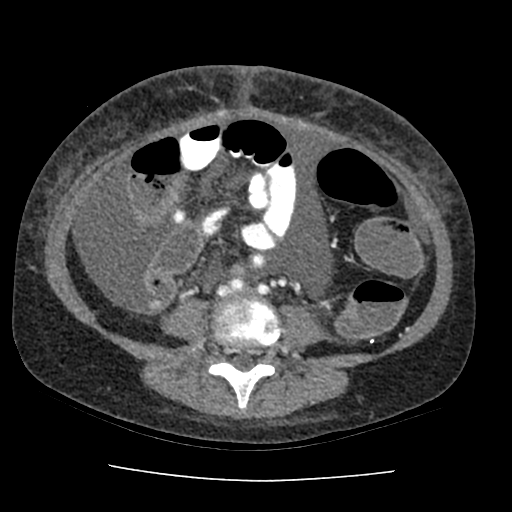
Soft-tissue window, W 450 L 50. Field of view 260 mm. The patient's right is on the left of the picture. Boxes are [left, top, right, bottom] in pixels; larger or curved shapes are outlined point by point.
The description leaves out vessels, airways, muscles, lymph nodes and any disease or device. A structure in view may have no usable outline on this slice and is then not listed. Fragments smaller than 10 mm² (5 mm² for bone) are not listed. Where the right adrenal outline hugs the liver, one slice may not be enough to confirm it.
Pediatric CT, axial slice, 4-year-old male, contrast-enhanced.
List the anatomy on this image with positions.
- Small intestine: [171, 208, 187, 222]; outline 239,118 266,119 284,134 295,163 295,205 283,239 265,251 267,264 249,273 232,275 230,266 252,249 242,237 242,228 257,222 266,211 264,208 256,209 248,202 248,184 252,175 261,168 243,155 234,158 220,150 203,169 188,173 182,161 180,135 194,126 211,122 224,126; outline 223,204 229,205 231,207 231,210 220,222 218,231 213,236 208,238 196,221 196,219 206,212; 24.0 cm²
- Large intestine: outline 167,134 175,134 179,138 180,158 186,175 185,187 175,205 160,221 139,228 134,222 126,189 128,157 139,145; outline 189,218 203,234 205,244 192,266 186,271 175,274 177,292 173,300 163,310 153,314 146,305 142,282 144,272 166,234 175,225; outline 346,144 357,146 369,153 390,172 400,190 399,201 394,207 386,210 363,209 332,200 317,189 313,176 315,162 328,150; outline 369,276 383,278 399,285 408,298 405,311 399,322 387,331 363,339 346,338 336,332 334,321 345,306 352,289; outline 375,216 392,216 404,220 410,225 424,254 423,265 416,276 403,278 388,274 368,265 359,256 354,244 354,232 360,222; 47.8 cm²
- Bones: outline 223,362 230,364 237,370 242,372 247,372 258,364 266,364 271,365 274,368 274,372 271,375 264,375 260,377 255,382 249,393 245,407 241,408 238,405 238,398 236,392 228,380 219,374 213,374 209,371 210,366 213,364; [225, 307, 235, 314]; outline 248,302 258,302 265,305 271,310 276,320 275,325 279,329 279,335 273,343 265,345 252,338 246,339 237,336 230,336 229,338 227,337 231,331 229,327 236,322 236,316 237,322 239,324 247,322 249,320 247,310 250,306
- Skin surface: outline 208,65 268,66 351,88 407,119 445,161 465,198 472,224 475,319 465,363 451,385 435,399 401,415 356,429 291,443 247,445 189,439 115,419 55,392 29,370 13,332 12,299 20,223 39,173 66,136 116,94 157,74